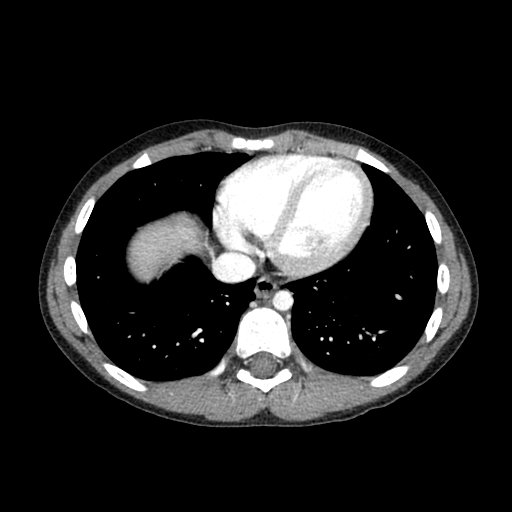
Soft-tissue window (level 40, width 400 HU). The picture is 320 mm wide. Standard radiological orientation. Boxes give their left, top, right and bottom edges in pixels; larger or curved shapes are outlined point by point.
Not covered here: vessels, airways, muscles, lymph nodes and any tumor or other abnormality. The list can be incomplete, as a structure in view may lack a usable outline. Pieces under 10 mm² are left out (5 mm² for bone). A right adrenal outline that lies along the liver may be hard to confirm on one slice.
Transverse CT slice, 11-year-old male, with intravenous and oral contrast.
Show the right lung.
Outline (204, 152) (243, 154) (245, 158) (222, 175) (206, 215) (193, 208) (178, 207) (135, 225) (123, 244) (123, 269) (136, 286) (148, 288) (194, 259) (227, 286) (253, 280) (251, 291) (254, 297) (239, 315) (231, 342) (212, 367) (201, 373) (170, 379) (147, 379) (121, 367) (98, 343) (78, 291) (78, 248) (94, 207) (121, 178) (168, 158) with a hole (197, 327) (204, 330) (201, 335) (205, 341) (202, 344) (196, 339) (187, 339).
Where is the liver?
Outline (179, 210) (194, 214) (205, 224) (214, 244) (210, 264) (193, 254) (188, 254) (156, 279) (142, 284) (137, 282) (128, 269) (125, 257) (130, 237) (139, 226).
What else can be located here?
Heart: outline (276, 153) (317, 155) (352, 162) (364, 172) (373, 193) (369, 221) (350, 250) (329, 267) (296, 279) (286, 277) (266, 259) (226, 247) (212, 222) (214, 201) (223, 179) (249, 162)
Spinal canal: left=251, top=353, right=275, bottom=377
Esophagus: left=255, top=278, right=276, bottom=297
Left lung: outline (365, 166) (388, 176) (419, 211) (431, 237) (437, 272) (431, 312) (412, 347) (381, 371) (357, 374) (323, 367) (299, 347) (292, 333) (295, 294) (288, 285) (313, 278) (311, 287) (317, 291) (320, 288) (317, 284) (328, 281) (325, 275) (351, 254) (370, 226) (374, 212) (374, 188) with a hole (396, 292) (404, 298) (402, 301) (393, 297) with a hole (363, 326) (369, 331) (387, 331) (375, 342) (366, 335) (360, 341) (357, 333)
Skeleton: left=63, top=257, right=75, bottom=284; outline (72, 302) (75, 302) (80, 307) (85, 317) (86, 331) (83, 331) (81, 329) (72, 313); outline (90, 199) (93, 200) (93, 206) (84, 226) (79, 232) (77, 232) (75, 230) (77, 218) (83, 206); outline (105, 364) (115, 366) (124, 371) (145, 388) (143, 390) (137, 390) (122, 383) (108, 372) (104, 366); left=134, top=154, right=150, bottom=167; left=213, top=363, right=223, bottom=374; left=232, top=138, right=273, bottom=149; left=237, top=308, right=290, bottom=357; outline (242, 369) (247, 371) (252, 377) (262, 380) (271, 379) (284, 369) (286, 369) (291, 375) (288, 379) (271, 387) (267, 391) (263, 391) (260, 388) (253, 386) (250, 383) (242, 381) (237, 377) (238, 372); outline (360, 149) (381, 162) (387, 168) (387, 171) (384, 171) (373, 165) (357, 159) (356, 156); outline (401, 366) (404, 366) (407, 369) (405, 373) (395, 381) (384, 386) (372, 385) (372, 381) (377, 377) (393, 368); outline (438, 308) (440, 308) (442, 312) (441, 320) (435, 333) (429, 340) (427, 338) (425, 330) (432, 314); outline (428, 212) (434, 216) (440, 227) (441, 239) (439, 242) (437, 242) (433, 238) (428, 227) (426, 221) (426, 214); left=438, top=264, right=449, bottom=292
Outer skin contour: outline (192, 119) (240, 126) (271, 126) (299, 121) (338, 124) (368, 134) (412, 160) (449, 206) (469, 245) (477, 272) (475, 316) (465, 338) (449, 359) (422, 384) (387, 405) (350, 419) (303, 427) (208, 427) (183, 423) (126, 403) (90, 380) (56, 344) (42, 316) (38, 279) (48, 238) (66, 200) (100, 159) (152, 128)